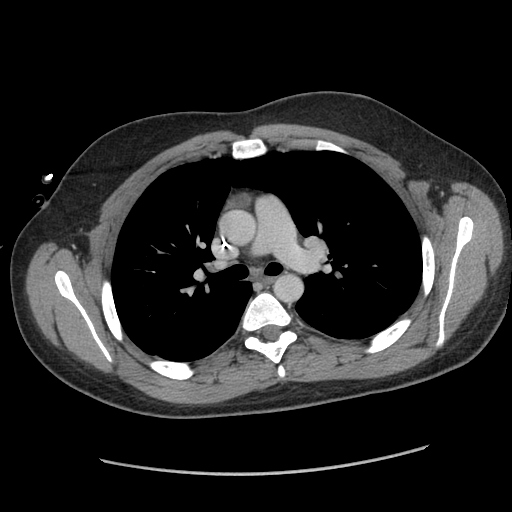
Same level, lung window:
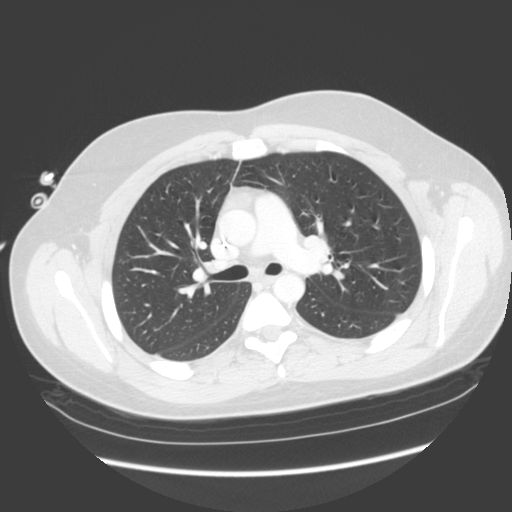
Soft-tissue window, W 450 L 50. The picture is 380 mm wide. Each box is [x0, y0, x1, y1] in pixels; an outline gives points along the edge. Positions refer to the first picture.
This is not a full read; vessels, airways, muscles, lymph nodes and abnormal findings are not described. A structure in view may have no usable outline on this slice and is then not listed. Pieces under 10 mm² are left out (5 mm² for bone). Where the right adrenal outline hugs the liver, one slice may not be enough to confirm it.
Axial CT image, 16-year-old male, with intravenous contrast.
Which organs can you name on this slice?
Right lung, left lung, esophagus and spinal canal.
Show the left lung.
Outline 324,150 350,156 372,170 401,201 419,239 421,280 413,300 386,327 366,337 329,335 303,319 296,310 309,276 332,274 337,280 344,276 332,266 334,259 329,256 330,248 320,219 315,220 317,233 305,236 278,195 266,189 232,185 243,160 271,152 285,154.
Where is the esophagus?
At [262, 276, 276, 286].
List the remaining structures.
- Right lung: outline 218,158 238,161 233,170 232,184 215,221 209,244 212,259 203,261 193,271 194,283 178,291 190,298 201,286 208,294 209,274 241,264 247,269 247,274 238,281 250,283 251,294 235,330 210,353 189,361 175,361 157,353 147,353 129,337 114,301 112,264 120,231 138,199 160,175 178,166 with a hole 197,233 206,243 203,250 191,244 with a hole 150,243 159,249 167,251 168,253 157,254 150,246
- Spinal canal: outline 268,325 276,325 279,327 279,333 273,339 268,339 264,335 264,328
- Bones: outline 58,271 63,271 68,276 74,295 92,323 97,336 109,354 111,359 110,360 107,359 94,339 84,317 76,305 59,292 55,283 55,275; outline 105,284 109,285 110,287 115,312 119,321 119,330 121,334 121,337 119,339 112,333 109,328 103,312 102,290; outline 157,361 182,363 191,372 191,375 184,379 175,379 165,376 156,371 152,367 151,365; outline 255,139 260,140 263,144 265,150 262,153 250,157 234,156 233,144 235,142; outline 264,293 269,294 276,299 289,316 289,321 285,325 267,323 256,329 246,329 243,325 247,309 256,297; outline 287,331 294,333 296,338 287,345 278,362 274,362 265,354 256,349 251,349 247,347 245,344 245,341 250,337 257,338 262,343 273,343 279,339 282,333; [278, 366, 284, 376]; [317, 141, 342, 151]; outline 404,320 408,320 409,324 403,333 393,343 382,350 374,352 369,351 369,349 373,345 375,337 378,334 394,324; outline 425,238 429,241 431,245 434,259 433,281 431,288 427,293 425,291 423,281 422,244; outline 464,217 468,217 473,223 472,236 469,241 463,245 456,261 452,292 443,317 444,337 442,342 440,344 437,344 440,330 439,316 449,286 449,274 452,259 456,249 459,221
- Skin surface: outline 325,91 360,94 389,106 471,156 499,186 510,218 510,293 496,331 471,360 431,379 390,391 285,411 173,419 134,413 94,399 64,383 36,358 20,332 14,312 10,286 12,250 42,200 95,140 119,126 149,116 174,112 237,112 295,94